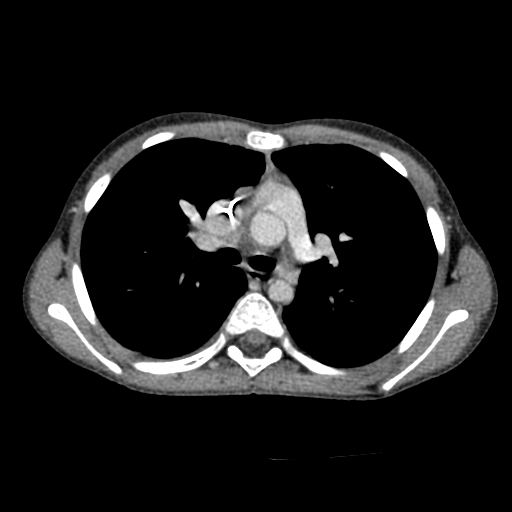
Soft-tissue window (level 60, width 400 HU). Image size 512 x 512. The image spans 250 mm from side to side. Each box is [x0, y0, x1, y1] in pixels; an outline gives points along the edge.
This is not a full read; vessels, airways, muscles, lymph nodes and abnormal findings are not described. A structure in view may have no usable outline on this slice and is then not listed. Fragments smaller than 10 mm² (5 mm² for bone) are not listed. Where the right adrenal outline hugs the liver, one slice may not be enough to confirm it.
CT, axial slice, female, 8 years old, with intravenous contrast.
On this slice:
[{"structure": "spinal canal", "location": ["[243, 330, 266, 347]"]},
{"structure": "right lung", "location": ["outline 185,138 258,152 263,156 263,170 254,183 240,185 230,195 213,200 203,214 194,201 183,197 178,199 177,205 184,216 179,221 187,229 183,236 202,252 232,248 239,255 239,260 225,265 238,268 247,286 220,325 200,345 180,355 156,357 143,347 133,349 122,344 100,320 82,269 82,235 93,208 129,162 148,148"], "area": "61.9 cm²"},
{"structure": "left lung", "location": ["outline 313,144 345,144 359,148 402,176 421,205 435,247 433,280 417,316 390,349 360,365 329,365 312,356 295,340 282,316 296,296 300,275 305,268 323,258 333,268 340,264 330,236 323,231 310,233 300,191 289,174 272,158 275,152 with a hole 341,231 355,238 339,242 337,235 with a hole 340,287 344,291 334,295 334,315 327,295"], "area": "58.1 cm²"},
{"structure": "esophagus", "location": ["[246, 269, 276, 283]"]},
{"structure": "bones", "location": ["outline 53,303 58,303 67,310 76,327 86,341 103,357 113,362 120,369 119,373 110,369 101,361 66,322 55,318 48,313 48,307", "outline 74,266 78,268 83,279 85,289 93,311 93,322 91,322 84,315 78,303 72,280 72,271", "[84, 175, 109, 210]", "outline 222,334 224,337 223,344 206,361 193,369 167,374 155,374 142,371 136,366 137,364 142,362 167,362 190,357 212,346 217,342", "[143, 132, 172, 147]", "[226, 293, 283, 336]", "outline 230,346 236,347 241,352 242,356 246,359 262,359 273,348 278,348 281,351 281,353 277,360 268,364 254,375 250,375 238,362 229,355 228,348", "[248, 131, 283, 149]", "outline 286,338 291,346 297,352 311,360 332,369 335,372 317,373 311,370 286,350 284,347 284,340", "[381, 153, 406, 175]", "outline 459,309 465,310 468,313 468,316 464,320 451,325 442,334 442,336 423,359 395,382 390,388 385,389 383,385 413,363 431,345 449,314", "outline 429,302 432,302 433,306 430,316 425,325 412,344 407,349 401,351 401,344 405,336", "outline 430,208 437,214 442,223 445,240 445,245 442,251 440,251 436,246 428,222 427,212"]},
{"structure": "skin surface", "location": ["outline 176,112 219,113 269,123 313,118 348,119 382,128 417,149 447,186 493,272 497,289 495,313 478,345 445,373 393,395 369,400 281,395 150,394 106,379 58,353 37,333 26,315 23,287 28,270 56,223 74,184 92,159 109,142 133,126"]}]